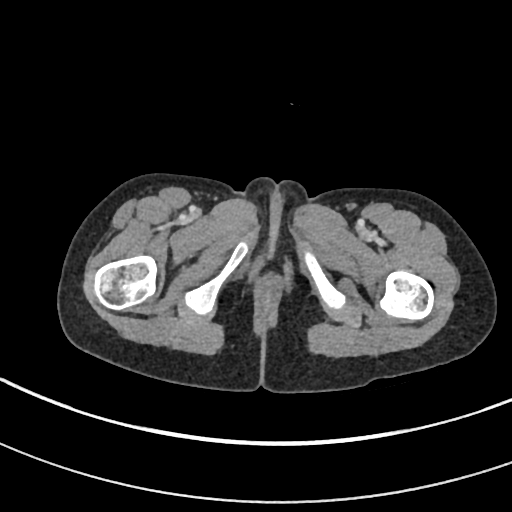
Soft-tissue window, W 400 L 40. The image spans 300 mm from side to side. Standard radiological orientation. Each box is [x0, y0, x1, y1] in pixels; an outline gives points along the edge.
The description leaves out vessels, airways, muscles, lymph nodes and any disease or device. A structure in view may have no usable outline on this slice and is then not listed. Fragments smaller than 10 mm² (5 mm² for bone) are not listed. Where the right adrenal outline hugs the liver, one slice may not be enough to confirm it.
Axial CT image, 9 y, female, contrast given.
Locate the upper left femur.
At [379, 271, 434, 319]; area 7.2 cm².
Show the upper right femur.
Outline 141,255 148,255 155,261 155,291 143,301 123,309 111,309 105,306 98,299 95,292 94,277 97,270 105,264; area 9.3 cm².
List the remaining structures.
Remaining bones: outline 242,242 246,245 247,251 221,283 215,296 212,308 205,313 198,313 186,303 186,294 217,277 229,261 236,247; outline 308,253 315,259 321,271 330,284 344,296 344,302 340,307 337,308 330,306 322,297 306,262 306,254
Body surface (skin): outline 151,173 198,176 235,187 259,178 270,178 295,182 314,193 341,188 393,188 421,194 438,204 459,224 485,262 495,289 493,325 482,342 461,359 363,387 327,393 199,389 145,377 102,361 73,344 60,324 57,292 62,265 76,231 92,209 124,182